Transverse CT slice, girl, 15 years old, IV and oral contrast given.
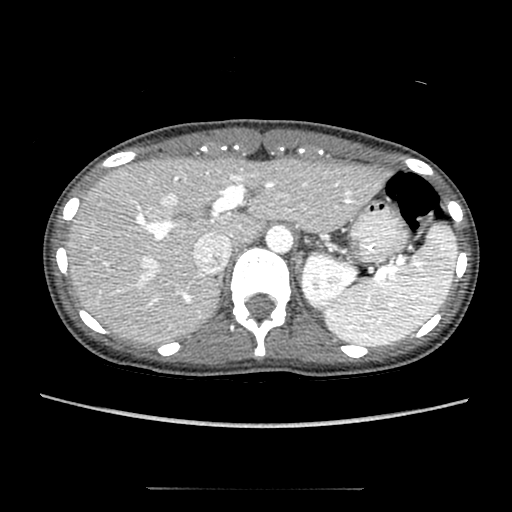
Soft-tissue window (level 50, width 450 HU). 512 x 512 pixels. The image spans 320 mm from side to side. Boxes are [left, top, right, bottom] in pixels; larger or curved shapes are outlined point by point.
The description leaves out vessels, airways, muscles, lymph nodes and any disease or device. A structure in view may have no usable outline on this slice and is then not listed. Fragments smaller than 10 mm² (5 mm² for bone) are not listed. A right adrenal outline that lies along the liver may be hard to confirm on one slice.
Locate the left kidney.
At [302, 253, 358, 305].
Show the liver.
Outline 286,157 381,165 395,170 347,221 335,229 318,232 282,219 269,218 258,234 231,252 221,272 219,297 213,312 199,326 178,338 157,344 127,341 107,330 81,306 68,275 66,238 84,196 104,175 126,164 158,158 274,160.
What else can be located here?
- Spinal canal: [246, 292, 274, 316]
- Spleen: outline 437,221 451,226 457,243 451,286 439,309 410,334 386,345 358,344 335,335 326,325 324,309 360,279 368,277 382,282 400,269 424,244 428,229
- Stomach: outline 378,198 395,210 409,229 410,238 401,252 396,253 386,261 368,264 353,259 348,254 347,231 354,216 367,204
- Large intestine: outline 401,168 406,168 419,174 436,188 451,221 445,218 433,219 427,224 421,235 416,238 399,210 383,193 386,184
- Skeleton: [56, 248, 67, 272]; [63, 198, 79, 219]; [80, 311, 104, 333]; [104, 152, 134, 166]; [158, 342, 179, 355]; outline 253,248 268,250 279,256 285,263 289,274 289,298 285,304 283,322 269,329 264,336 265,351 262,355 255,353 257,341 254,334 239,323 234,315 230,287 236,262 244,252 with a hole 256,292 267,293 276,302 270,318 260,325 249,317 244,305 246,299; [342, 344, 366, 357]; [406, 159, 431, 174]; [417, 314, 439, 336]; [448, 202, 462, 221]; [456, 253, 467, 276]
- Outer skin contour: outline 238,118 301,120 363,132 417,152 454,184 475,225 479,265 475,288 463,317 436,349 412,363 360,375 313,377 268,372 193,377 112,363 88,350 70,332 50,296 43,263 46,226 65,188 95,158 130,138 175,124